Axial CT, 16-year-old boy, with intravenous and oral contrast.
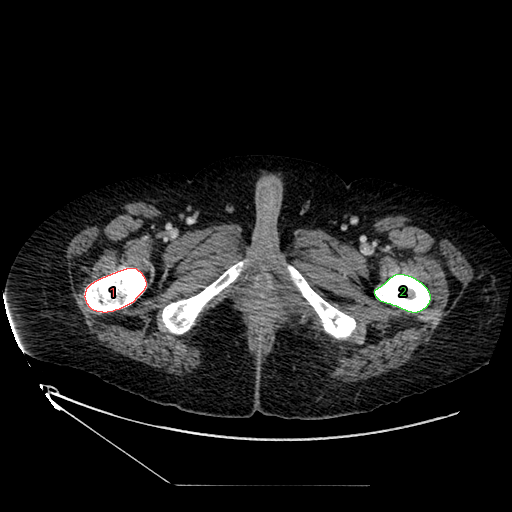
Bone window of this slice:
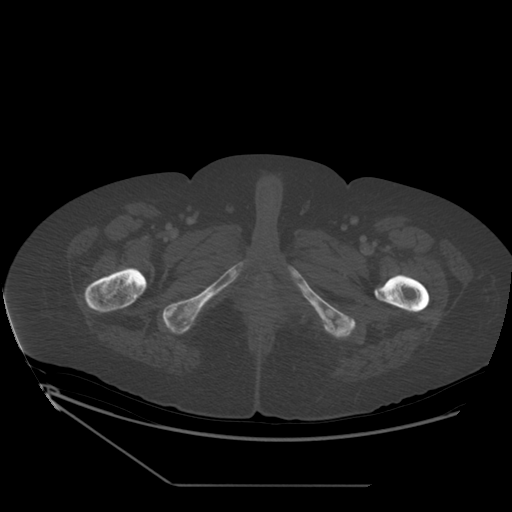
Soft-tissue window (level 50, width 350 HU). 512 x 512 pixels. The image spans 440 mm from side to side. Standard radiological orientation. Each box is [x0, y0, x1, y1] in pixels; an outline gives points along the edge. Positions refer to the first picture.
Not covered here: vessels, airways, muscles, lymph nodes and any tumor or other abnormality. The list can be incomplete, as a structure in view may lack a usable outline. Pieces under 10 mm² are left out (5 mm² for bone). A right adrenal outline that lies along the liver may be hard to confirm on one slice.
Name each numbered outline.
1: right proximal femur
2: left proximal femur
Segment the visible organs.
Rectum: [251, 306, 271, 322]
Right proximal femur: [84, 268, 146, 312]
Left proximal femur: [374, 274, 430, 312]
Other bones: outline 239,262 242,262 243,264 236,278 206,302 186,331 182,333 174,333 165,326 162,321 162,311 166,306 173,302 197,295 215,282 230,267; outline 290,266 298,271 308,285 323,300 351,317 355,321 355,327 348,336 343,338 335,337 324,329 323,323 317,312 292,279 288,269
Skin surface: outline 248,154 300,158 321,164 345,180 376,178 421,190 458,206 482,223 511,254 509,295 497,339 485,364 454,381 366,413 308,421 261,413 247,417 209,417 188,413 148,401 85,371 33,359 22,351 8,319 2,290 18,251 51,214 70,201 108,184 166,172 191,176 217,160